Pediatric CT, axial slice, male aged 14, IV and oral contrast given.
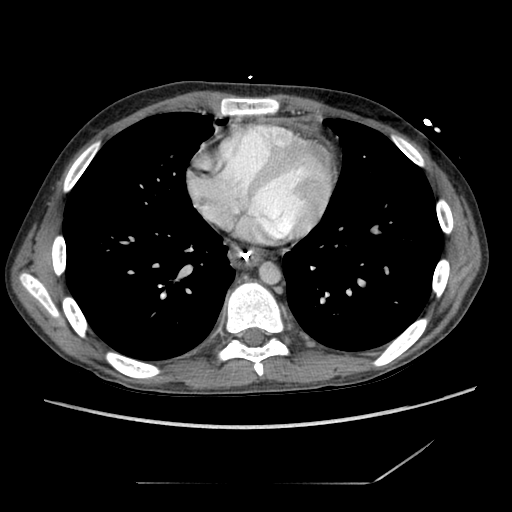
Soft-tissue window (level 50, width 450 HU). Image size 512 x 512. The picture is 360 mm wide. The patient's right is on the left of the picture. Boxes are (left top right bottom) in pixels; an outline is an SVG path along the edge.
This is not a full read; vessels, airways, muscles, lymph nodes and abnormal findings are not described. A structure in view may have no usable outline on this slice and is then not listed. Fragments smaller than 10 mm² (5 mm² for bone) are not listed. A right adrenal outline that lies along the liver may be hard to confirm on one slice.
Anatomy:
The spinal canal is at outline M250 328L259 329L263 333V339L257 345H252L246 342L244 339V332Z. Right lung: outline M173 112H191L211 119L212 133L197 146L187 162L185 190L195 211L226 247L225 257L234 273L213 326L196 345L172 357L141 359L109 345L92 328L74 298L66 281L64 210L76 183L109 140L141 120Z with a hole M129 235L136 239L130 245L124 246L117 241Z with a hole M191 243L194 245V250L184 252L183 250Z with a hole M186 263H191L194 270L180 282H169L168 279L173 278Z with a hole M158 283H165L168 289V296L162 301L159 300L160 289L156 287Z. The left lung is at outline M329 120H348L375 130L410 160L423 173L431 189L435 217L441 231V250L423 308L394 337L368 349H337L321 343L304 330L288 304L284 255L322 220L342 171L344 146L326 123Z with a hole M375 223L380 225V236L367 231Z with a hole M385 265L390 269L388 276L381 270Z with a hole M358 276L368 283L365 289L355 282Z with a hole M347 287L353 292L350 298L344 293Z with a hole M326 289L330 296L322 305L319 296Z. The heart is at outline M249 123L279 126L302 138L315 140L335 160L333 185L319 218L307 233L293 241L264 246L235 237L203 217L188 190L187 172L193 167L194 156L204 148H215L232 131Z. The esophagus is at outline M233 242L246 244L261 250L264 253L262 262L257 267L247 270L238 269L234 267L228 254L230 245Z. Skeleton: outline M23 274L31 276L44 287L58 313L57 316L52 315L43 304L27 289L21 279V276Z; outline M59 236L63 239L65 245V266L64 269L59 274H57L53 268L51 254L53 243L55 239Z; outline M66 298H71L75 302L85 319L86 328L83 336H81L73 328L63 310V301Z; outline M93 143H98V149L73 185L69 189L65 190L64 183L66 173L72 161L77 155Z; outline M109 353L117 354L145 364H149L155 367L158 370V372L155 375L143 378L126 375L115 368L109 362L107 359V355Z; outline M272 339H275L282 343L286 347L287 353L271 355L261 360L260 363L262 365L263 372L260 375L254 369L255 363L251 360L243 357H232L227 359H222L220 357V352L233 340H237L248 348H256L263 347Z; outline M231 98L270 99L274 100L277 103V108L273 112L266 113L225 115L221 111L222 101L224 99Z; outline M249 283H254L265 289L273 298L279 311V318L282 325L280 331L269 332L257 326L248 327L235 333L228 330V301L237 288Z; outline M419 320L426 321L424 330L420 336L407 349L391 361L382 365H376V360L382 355L388 347L412 324Z; outline M392 137L396 139L400 138L411 145L421 156L423 164L420 165L408 157L396 144Z; outline M442 260H445L448 263L449 274L445 287L442 292L438 295L433 288V277L436 266Z; outline M440 201H444L447 204L452 214L453 225L449 232H446L442 229L438 219L436 207Z. Outer skin contour at outline M190 80L338 90L376 102L424 131L469 186L487 241L485 275L458 323L420 356L365 383L272 395L185 397L133 391L101 379L52 351L20 315L3 278L10 249L30 206L60 153L95 115L136 92Z.